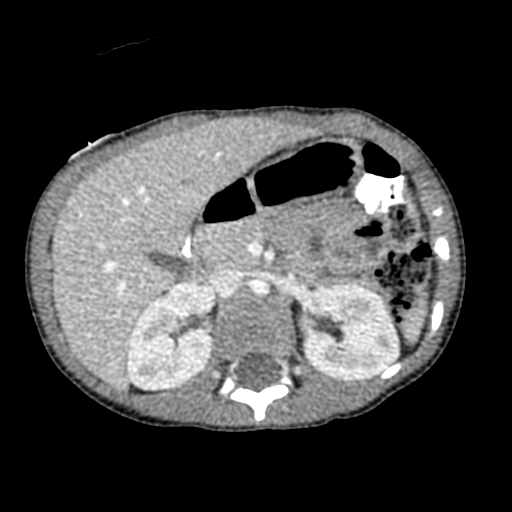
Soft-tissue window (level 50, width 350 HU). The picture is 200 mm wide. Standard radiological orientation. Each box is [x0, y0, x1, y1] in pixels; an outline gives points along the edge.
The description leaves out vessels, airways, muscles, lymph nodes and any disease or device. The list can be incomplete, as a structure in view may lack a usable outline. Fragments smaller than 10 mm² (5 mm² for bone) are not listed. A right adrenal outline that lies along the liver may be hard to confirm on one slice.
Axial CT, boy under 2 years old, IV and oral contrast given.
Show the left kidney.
Outline 338,284 352,284 380,297 395,335 398,348 395,361 366,378 340,380 330,377 316,369 304,351 304,340 311,334 324,332 336,343 344,338 340,327 344,322 335,323 316,294 319,287.
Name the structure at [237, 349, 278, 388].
Spinal canal.
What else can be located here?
- Liver: outline 236,116 255,116 308,126 322,134 273,151 216,188 198,210 174,255 155,248 147,253 154,266 171,272 174,284 136,318 126,345 128,381 122,390 116,389 79,360 57,316 52,250 60,213 70,194 85,177 122,152 148,140
- Right kidney: outline 180,282 197,287 203,300 203,310 179,317 168,336 175,341 191,329 204,330 210,337 208,358 203,368 184,384 147,390 134,384 128,373 130,336 143,311
- Gallbladder: [148, 251, 187, 273]
- Large intestine: [179, 232, 191, 257]; outline 366,138 388,148 400,161 419,206 423,230 434,251 429,283 399,329 388,313 388,297 372,275 372,270 382,263 395,243 388,228 388,218 382,213 380,202 373,215 366,214 365,205 358,202 353,191 362,174 360,144
- Duodenum: outline 241,175 245,177 249,185 258,211 243,219 223,223 213,231 213,253 218,270 210,274 202,273 194,263 192,242 193,231 200,211 213,194
- Pancreas: [216, 220, 260, 265]
- Stomach: outline 323,137 354,138 358,141 360,169 354,183 342,194 260,211 248,175 267,160
- Small intestine: outline 342,196 351,197 362,208 361,213 366,218 374,218 378,209 386,221 392,242 368,270 381,294 350,280 310,287 298,274 277,268 278,255 271,242 265,246 261,244 262,214 274,216
- Spleen: [404, 299, 427, 341]
- Bones: outline 284,377 286,377 290,382 283,384 288,389 287,393 280,398 272,400 266,406 264,411 264,417 262,419 257,420 255,418 254,410 249,404 232,399 230,396 238,388 248,389 254,392 260,392 268,387 280,385 283,382 282,379; [382, 364, 400, 378]; [432, 302, 443, 330]; [434, 237, 448, 259]
- Skin surface: outline 267,105 346,107 367,112 402,132 431,160 455,202 465,246 463,299 449,341 427,371 382,403 359,415 312,427 243,432 163,427 141,423 107,409 82,392 58,369 42,343 30,310 24,278 24,252 30,219 42,191 74,153 107,134 184,110